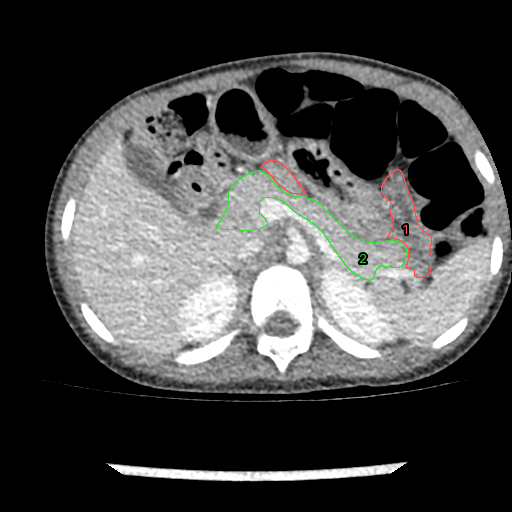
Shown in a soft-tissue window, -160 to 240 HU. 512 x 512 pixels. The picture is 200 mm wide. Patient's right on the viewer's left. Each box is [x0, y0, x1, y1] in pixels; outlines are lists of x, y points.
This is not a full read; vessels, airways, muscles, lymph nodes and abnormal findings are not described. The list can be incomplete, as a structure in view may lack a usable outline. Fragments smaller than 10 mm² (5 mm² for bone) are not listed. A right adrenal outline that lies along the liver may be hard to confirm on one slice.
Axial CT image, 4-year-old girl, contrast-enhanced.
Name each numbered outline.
1: small intestine
2: pancreas
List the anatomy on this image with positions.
Spinal canal: [267, 312, 294, 337]
Liver: outline 116,140 119,166 126,177 181,215 196,233 233,231 253,234 239,247 228,267 202,280 185,295 176,313 182,344 170,351 141,349 117,337 95,311 78,273 74,247 78,207 92,171
Gallbladder: outline 132,140 141,141 155,151 161,162 162,179 165,182 172,183 177,189 178,196 175,201 168,202 159,198 134,182 126,174 120,161 119,152 124,144
Spleen: outline 481,240 489,244 487,270 479,292 464,312 445,329 430,337 409,338 398,334 377,306 368,287 378,278 385,278 397,283 406,293 424,290 456,253
Stomach: outline 232,86 242,86 252,93 275,132 275,152 267,159 257,162 241,159 225,149 214,133 211,122 214,100 222,90; outline 295,140 321,143 346,171 373,190 391,223 386,233 375,238 364,238 355,234 297,178 287,159 288,144
Pancreas: outline 257,170 267,174 287,194 310,198 321,204 357,238 368,242 401,242 406,248 403,264 399,267 379,266 370,280 356,275 315,225 281,200 272,197 264,197 259,202 259,212 267,221 265,226 252,230 217,228 227,207 231,186 242,176
Duodenum: [193, 195, 225, 232]
Small intestine: outline 273,159 281,162 290,171 303,188 305,195 291,193 285,190 263,168 262,164 264,162; outline 395,169 400,170 403,174 413,202 417,223 431,237 429,249 431,268 430,272 422,277 416,277 414,271 406,267 408,259 406,245 402,241 388,236 393,225 389,211 391,204 383,195 381,186 386,177
Large intestine: outline 188,92 201,92 209,97 209,133 232,163 228,187 206,197 191,214 179,207 179,187 164,175 163,162 157,151 132,132 137,119 145,112; outline 268,66 317,68 348,74 368,85 385,87 414,98 432,110 462,145 485,188 484,215 489,235 461,246 446,259 434,258 434,238 419,222 416,197 407,183 404,162 397,159 384,175 365,181 349,171 321,140 281,136 252,88 255,76
Right kidney: outline 220,275 231,276 236,285 236,303 229,321 221,331 204,341 186,341 180,333 178,323 179,311 184,300 197,286
Left kidney: outline 328,267 341,270 362,287 393,330 395,334 393,341 385,343 362,341 347,333 337,323 326,304 322,290 322,273
Skeleton: [61, 199, 75, 238]; [82, 304, 113, 341]; outline 234,331 237,331 232,336 228,345 218,354 204,361 193,364 185,364 177,361 176,359 182,353 203,347; outline 276,265 297,270 302,275 308,288 312,309 313,328 308,348 296,354 283,371 268,355 258,351 259,338 264,334 279,338 292,336 301,326 300,322 286,309 276,309 258,325 254,321 251,309 252,292 258,276 264,270; outline 319,317 322,317 335,329 349,338 373,350 376,350 379,355 369,358 358,357 344,350 318,325; [432, 318, 466, 348]; [475, 152, 493, 182]; [489, 237, 502, 274]
Outer skin contour: outline 306,54 350,55 391,64 434,80 456,99 478,132 499,186 510,203 507,208 511,239 511,272 507,291 510,295 484,333 462,356 445,369 406,384 296,395 224,395 160,390 116,374 98,360 74,333 56,301 48,276 46,215 54,183 68,153 100,115 137,90 225,62